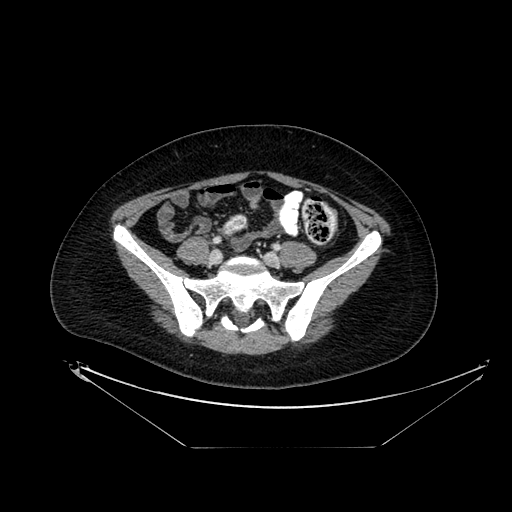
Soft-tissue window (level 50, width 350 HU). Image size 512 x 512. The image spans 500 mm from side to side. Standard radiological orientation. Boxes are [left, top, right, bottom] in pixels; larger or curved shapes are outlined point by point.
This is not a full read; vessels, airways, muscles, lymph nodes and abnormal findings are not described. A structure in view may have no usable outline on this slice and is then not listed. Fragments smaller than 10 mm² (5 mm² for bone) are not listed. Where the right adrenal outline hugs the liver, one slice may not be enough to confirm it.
Transverse CT slice, female, 16 years old, with intravenous and oral contrast.
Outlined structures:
Small intestine: outline 166,201 169,202 175,210 171,218 171,221 174,225 172,228 173,231 176,234 181,234 189,228 191,229 190,232 183,239 174,243 168,241 161,234 156,222 156,213 158,209; [170, 192, 189, 207]; [193, 215, 211, 234]; outline 253,179 260,180 264,187 269,186 282,194 287,194 292,190 300,190 304,193 298,211 298,233 295,237 287,233 274,233 269,237 257,237 244,250 235,252 230,246 228,237 239,237 251,231 263,230 274,215 270,204 262,195 257,208 253,210 249,206 250,201 236,189 231,195 219,199 214,207 210,208 200,203 198,192 207,186 227,183 240,184
Large intestine: [222, 213, 247, 233]; [302, 196, 339, 244]
Bones: outline 118,225 154,262 183,280 209,280 224,270 241,276 266,271 280,282 303,282 305,287 312,280 342,266 367,235 376,231 380,242 371,254 336,276 324,288 299,339 292,339 286,329 286,320 303,288 287,299 279,319 275,320 270,305 261,297 243,310 227,295 207,315 204,296 187,287 186,291 201,312 201,323 191,335 186,335 180,328 172,299 162,281 146,263 114,238; outline 224,317 226,317 236,326 237,329 232,330 226,328 221,321; [229, 257, 256, 264]; outline 258,319 260,319 263,322 262,326 253,331 242,331
Skin surface: outline 238,124 285,124 330,136 373,161 406,194 423,222 433,251 437,303 426,332 405,354 373,369 314,385 287,389 237,389 210,385 172,373 105,343 74,335 60,324 50,300 52,266 68,229 90,197 122,168 171,140 202,130